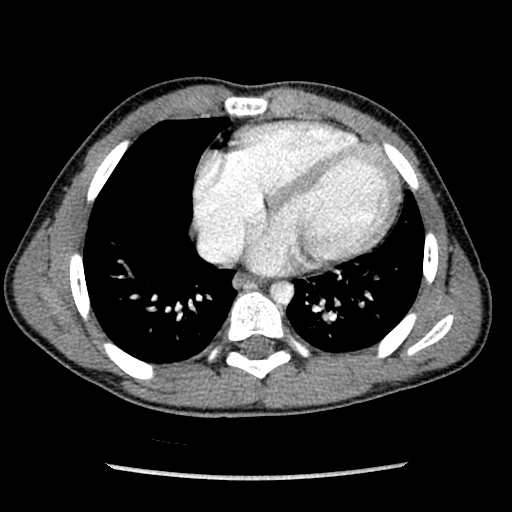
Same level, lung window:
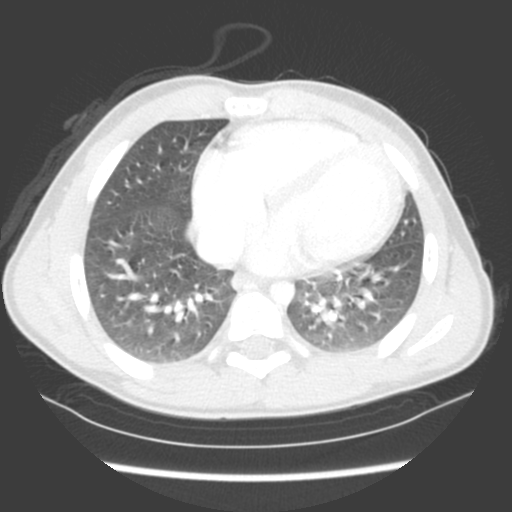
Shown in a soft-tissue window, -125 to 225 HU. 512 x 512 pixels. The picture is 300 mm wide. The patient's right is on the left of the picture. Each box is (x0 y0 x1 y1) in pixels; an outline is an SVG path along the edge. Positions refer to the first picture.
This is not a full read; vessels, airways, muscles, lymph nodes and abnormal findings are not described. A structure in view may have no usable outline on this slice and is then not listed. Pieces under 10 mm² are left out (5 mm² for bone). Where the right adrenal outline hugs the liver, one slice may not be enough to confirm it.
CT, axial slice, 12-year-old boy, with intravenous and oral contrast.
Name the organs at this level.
Right lung, heart, esophagus, spinal canal and left lung.
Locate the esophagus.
At (243 274 270 285).
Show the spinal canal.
At (245 335 270 358).
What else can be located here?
- Right lung: outline M209 118H225L228 123L206 145L195 164L191 179V217L185 236L204 262L217 270L231 271L229 284L235 293L224 319L203 348L177 359L145 358L120 346L105 331L94 310L84 270L90 217L108 179L143 134L167 120Z with a hole M118 257L125 259L138 277L136 280H116L107 275L125 272L115 262Z with a hole M136 291L144 297L128 300L127 296Z with a hole M154 291L158 293L157 304L160 306L176 299L184 301L194 291L210 293L214 300L199 304L197 317L190 313L186 320L178 323L171 313H148L143 309Z
- Heart: outline M267 117H304L337 124L364 138L393 165L401 183L399 208L386 234L365 254L335 269L282 278L242 269L218 258L206 248L196 227L192 206L198 163L209 145L225 129Z
- Left lung: outline M407 194L412 196L421 220L423 255L419 285L403 316L382 337L365 345L337 347L324 341L315 345L304 338L287 313L296 294V283L303 281L315 289L318 280L330 278L341 282L346 272L361 266L362 260L376 252L391 234L402 214Z with a hole M367 268L381 278L375 282L369 275L361 279L359 275Z with a hole M364 287L372 293L374 301L360 309L349 296L360 298V290Z with a hole M306 291L310 294V301H314L318 293L324 297L336 295L343 304L341 313L345 319L341 321L344 324L332 330L317 322V317L303 304Z
- Bones: (69 255 89 317); outline M123 142H126L124 151L96 195L93 198L89 199L88 190L97 169L110 152Z; outline M105 344H111L128 355L149 365L151 367L152 372L151 376L143 379L134 377L125 372L108 355L104 346Z; (209 345 222 359); (226 98 266 115); outline M281 351L288 354L289 359L286 362L271 369L261 378L237 366L230 365L227 362V359L232 352H235L249 360H266L273 354Z; (228 292 282 340); (295 342 306 355); outline M410 314H413L415 316V319L408 334L393 351L385 356H379V346L382 340Z; outline M385 144L396 149L411 166L417 180V186L415 188L404 178L388 157L384 147Z; outline M449 315L452 317L451 324L448 330L438 340L422 347L412 354L408 353V350L412 346L421 340L437 323Z; (423 234 438 281)
- Skin surface: outline M186 76H205L242 84L289 80L320 82L365 96L402 120L419 139L439 172L489 283L492 319L478 354L461 369L440 379L336 409L265 417H190L148 409L119 398L78 376L34 343L9 313L1 296V277L41 201L69 158L110 111L144 88Z